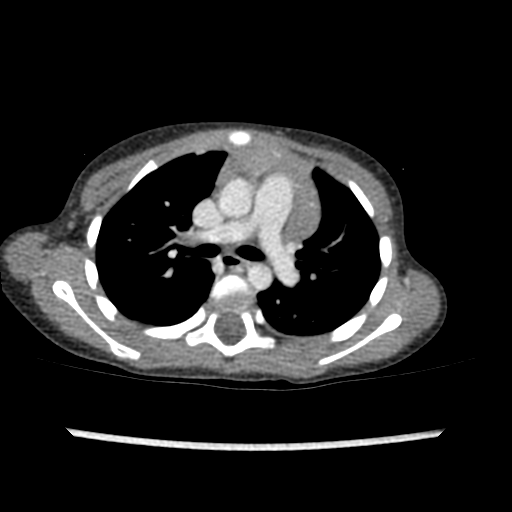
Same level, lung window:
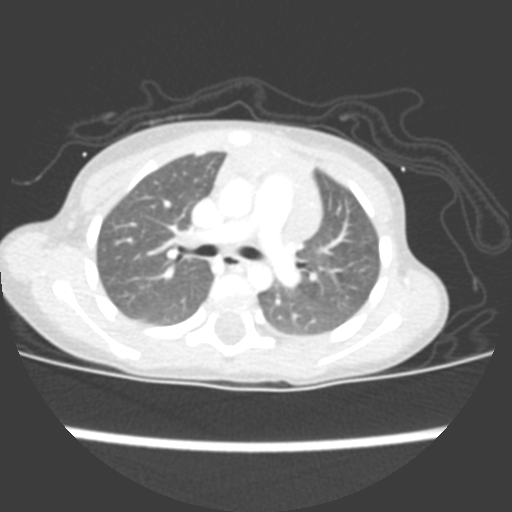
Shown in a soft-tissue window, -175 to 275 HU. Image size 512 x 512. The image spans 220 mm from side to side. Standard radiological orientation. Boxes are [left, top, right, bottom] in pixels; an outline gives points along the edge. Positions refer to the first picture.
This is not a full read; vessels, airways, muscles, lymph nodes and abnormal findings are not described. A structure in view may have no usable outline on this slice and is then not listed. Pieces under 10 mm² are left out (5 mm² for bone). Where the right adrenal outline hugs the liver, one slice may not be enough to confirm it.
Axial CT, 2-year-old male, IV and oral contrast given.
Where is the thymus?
Outline 243,148 284,152 307,165 318,199 319,219 314,230 305,238 301,240 284,238 288,218 296,198 294,179 287,171 277,170 266,173 259,186 242,173 217,185 219,175 228,158.
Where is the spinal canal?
At [217, 314, 244, 341].
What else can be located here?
Right lung: outline 210,151 225,154 213,188 193,207 191,224 187,229 172,228 173,240 186,248 203,244 213,244 218,248 218,252 208,259 213,281 207,297 192,315 178,323 158,325 131,319 111,301 100,281 96,244 102,222 116,203 151,172 186,154 201,155
Left lung: outline 319,172 346,188 371,222 377,235 379,272 363,304 342,323 317,333 288,332 277,328 266,318 258,295 272,287 292,291 302,280 302,265 307,261 302,254 305,242 317,232 322,222 322,199 315,178 with a hole 343,230 343,239 327,254 318,251
Esophagus: [219, 253, 244, 272]
Skeleton: outline 58,280 62,280 70,286 75,300 82,311 90,320 113,340 119,344 138,352 139,356 136,359 127,356 123,357 115,354 105,339 66,301 58,297 54,293 52,286; [85, 259, 97, 288]; [87, 216, 101, 247]; [96, 296, 116, 320]; outline 150,160 154,162 156,167 147,172 129,188 129,185 135,176; outline 201,308 205,313 203,320 199,324 184,332 179,337 158,338 148,335 145,332 146,330 151,328 169,327 180,324 191,318; outline 244,312 247,312 251,316 253,327 259,337 270,338 273,340 272,347 249,347 233,355 226,355 210,343 200,342 195,345 189,345 186,341 186,336 189,333 194,332 204,326 210,315 216,314 213,331 217,338 226,346 235,345 244,338 247,333 241,316; [212, 275, 247, 298]; [229, 132, 249, 144]; [256, 310, 264, 323]; outline 393,313 396,313 401,317 401,321 398,326 392,330 387,331 371,339 365,344 333,361 325,364 319,363 321,359 350,348 361,341 380,326 384,320; [332, 314, 365, 341]; outline 350,181 356,184 371,204 373,208 372,215 370,215 367,212 351,189 349,185; [370, 277, 387, 305]; [380, 236, 392, 266]
Outer skin contour: outline 192,122 251,122 300,128 343,140 374,158 389,174 399,193 405,238 411,252 443,291 445,312 435,334 410,356 384,369 316,383 280,383 138,375 78,357 37,330 1,293 1,238 53,216 85,167 109,147 146,130